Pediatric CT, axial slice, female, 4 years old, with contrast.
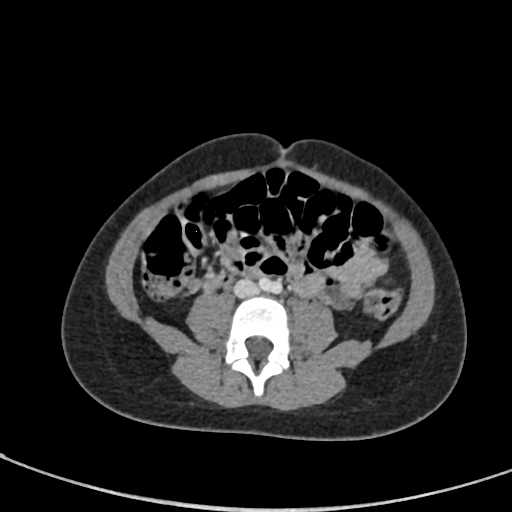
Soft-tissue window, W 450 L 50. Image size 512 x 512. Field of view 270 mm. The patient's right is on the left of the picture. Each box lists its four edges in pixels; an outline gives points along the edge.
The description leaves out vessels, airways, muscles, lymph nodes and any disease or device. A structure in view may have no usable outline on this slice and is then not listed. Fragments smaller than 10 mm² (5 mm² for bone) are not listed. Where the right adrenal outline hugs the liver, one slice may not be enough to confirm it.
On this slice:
The small intestine is at outline (270, 166) (299, 170) (333, 190) (367, 200) (390, 224) (396, 240) (387, 274) (364, 290) (353, 309) (337, 311) (323, 300) (302, 298) (278, 277) (261, 277) (256, 281) (245, 277) (237, 280) (230, 292) (188, 291) (187, 284) (193, 278) (212, 279) (221, 270) (222, 249) (212, 228) (205, 225) (204, 248) (196, 256) (183, 239) (182, 220) (172, 207) (193, 194). The large intestine is at outline (167, 213) (175, 214) (180, 220) (181, 240) (195, 259) (195, 273) (176, 296) (163, 302) (156, 302) (144, 293) (140, 250) (155, 224); left=362, top=287, right=403, bottom=319. Bones: outline (260, 297) (273, 300) (284, 309) (289, 349) (287, 367) (268, 377) (263, 382) (262, 393) (256, 395) (251, 379) (243, 372) (233, 369) (232, 364) (226, 361) (226, 355) (227, 342) (230, 338) (236, 310) (243, 302) with a hole (251, 335) (264, 335) (274, 345) (268, 356) (269, 361) (258, 376) (253, 374) (245, 359) (248, 354) (244, 340). The skin surface is at outline (240, 133) (263, 134) (286, 142) (324, 140) (346, 148) (390, 174) (433, 222) (457, 273) (465, 312) (466, 346) (453, 389) (434, 411) (420, 421) (386, 435) (346, 441) (176, 429) (136, 421) (108, 409) (92, 398) (74, 377) (62, 346) (62, 313) (76, 269) (97, 231) (129, 195) (172, 160) (208, 140).